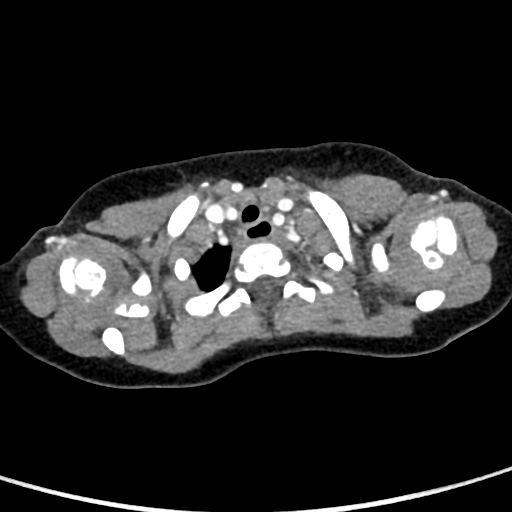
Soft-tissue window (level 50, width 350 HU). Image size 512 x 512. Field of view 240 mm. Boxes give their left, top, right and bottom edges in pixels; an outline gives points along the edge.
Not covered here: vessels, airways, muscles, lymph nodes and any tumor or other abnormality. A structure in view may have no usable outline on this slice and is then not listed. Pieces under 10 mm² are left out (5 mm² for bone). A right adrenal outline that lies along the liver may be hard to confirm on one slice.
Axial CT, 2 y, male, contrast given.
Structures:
Spinal canal: left=251, top=279, right=280, bottom=305
Right lung: left=193, top=246, right=229, bottom=290
Esophagus: left=241, top=217, right=274, bottom=241
Skeleton: left=60, top=258, right=105, bottom=295; left=102, top=327, right=123, bottom=353; left=116, top=304, right=148, bottom=316; left=132, top=275, right=150, bottom=295; outline (190, 196) (195, 196) (198, 200) (196, 212) (184, 229) (179, 234) (172, 236) (168, 232) (168, 223) (170, 217) (174, 210); left=174, top=258, right=189, bottom=280; outline (224, 284) (228, 287) (227, 291) (217, 301) (209, 313) (205, 315) (193, 315) (186, 309) (186, 304) (190, 299) (209, 293); left=219, top=288, right=249, bottom=315; left=235, top=244, right=289, bottom=281; left=283, top=281, right=315, bottom=301; outline (311, 192) (320, 192) (325, 194) (332, 199) (344, 213) (348, 225) (348, 243) (352, 258) (350, 261) (345, 258) (329, 228) (312, 204) (309, 198); left=313, top=280, right=332, bottom=293; left=324, top=253, right=342, bottom=270; left=372, top=244, right=387, bottom=271; left=411, top=217, right=456, bottom=268; left=416, top=290, right=444, bottom=310
Outer skin contour: outline (336, 141) (376, 146) (423, 172) (454, 180) (510, 206) (510, 307) (444, 347) (421, 355) (368, 357) (322, 351) (289, 353) (249, 363) (204, 385) (171, 389) (120, 389) (90, 383) (33, 357) (1, 335) (1, 259) (57, 220) (93, 184) (124, 170) (204, 154)